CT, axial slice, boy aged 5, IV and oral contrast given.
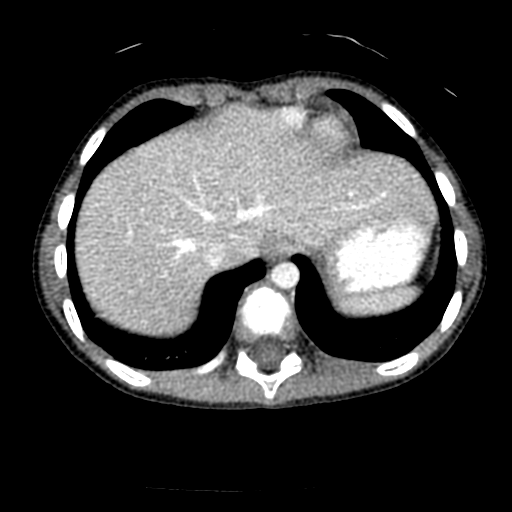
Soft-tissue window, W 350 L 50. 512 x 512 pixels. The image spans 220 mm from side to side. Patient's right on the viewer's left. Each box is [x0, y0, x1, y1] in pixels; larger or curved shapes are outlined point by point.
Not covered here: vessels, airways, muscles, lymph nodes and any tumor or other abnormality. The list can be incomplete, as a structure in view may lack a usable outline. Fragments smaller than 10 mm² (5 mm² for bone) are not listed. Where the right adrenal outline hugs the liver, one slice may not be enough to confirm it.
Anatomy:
[{"structure": "spinal canal", "location": ["outline 262,338 273,338 278,340 283,345 284,348 283,357 279,363 268,369 256,363 253,360 250,351 252,344"]},
{"structure": "right lung", "location": ["outline 72,272 91,316 113,334 120,338 139,344 150,352 145,354 140,361 127,361 115,355 90,336 82,323 74,300 72,287 73,282 71,278", "outline 154,100 178,104 188,108 189,114 180,122 124,149 104,164 81,191 86,167 112,128 137,107", "outline 254,261 261,264 263,273 243,287 235,304 231,327 226,339 208,359 195,361 189,357 182,340 200,319 208,284 215,277"]},
{"structure": "left lung", "location": ["outline 442,207 451,227 455,267 451,294 435,326 409,349 386,359 337,355 322,348 305,330 298,316 296,293 301,270 296,258 303,258 312,267 329,308 339,319 354,325 387,320 417,304 436,278 443,244", "outline 335,91 350,92 364,99 382,112 407,135 417,146 433,184 405,156 364,144 354,117 342,103 332,96"]},
{"structure": "heart", "location": ["outline 283,107 300,107 328,112 334,115 345,127 348,132 348,136 345,140 340,142 326,143 304,128 283,118 277,112 278,109"]},
{"structure": "esophagus", "location": ["[266, 236, 293, 254]"]},
{"structure": "liver", "location": ["outline 229,102 267,110 282,124 304,134 324,149 377,152 403,159 427,185 438,219 416,207 390,207 346,225 318,247 308,247 288,233 273,231 263,238 261,250 256,255 213,273 205,280 194,318 183,331 171,336 151,336 128,331 105,320 88,301 76,261 77,220 91,185 107,165 124,153"]},
{"structure": "spleen", "location": ["outline 414,285 420,288 420,293 414,301 400,309 376,315 361,317 351,317 345,315 335,308 331,299 332,296 340,298 369,296"]},
{"structure": "stomach", "location": ["outline 404,208 416,210 433,222 429,246 412,280 374,293 341,294 326,269 326,245 342,231 366,218"]},
{"structure": "skeleton", "location": ["[54, 245, 66, 277]", "[58, 195, 73, 228]", "[63, 299, 82, 339]", "[81, 129, 104, 163]", "outline 107,360 118,362 142,374 150,380 149,383 142,386 137,386 127,382 108,367 106,364", "[198, 359, 220, 373]", "outline 242,351 256,365 255,368 257,372 266,376 270,376 277,373 281,369 280,365 282,361 292,353 294,353 300,359 300,369 285,378 277,386 275,392 270,398 265,395 263,387 257,381 250,377 242,375 236,367 238,356", "outline 262,287 278,293 287,304 289,311 285,315 278,332 254,332 244,322 243,308 248,297 255,290", "outline 411,353 417,354 417,360 409,369 395,375 383,375 378,372 377,369 381,365", "[383, 104, 414, 135]", "[436, 172, 454, 205]", "[441, 292, 461, 331]", "[454, 230, 467, 264]"]},
{"structure": "outer skin contour", "location": ["outline 297,70 330,71 379,90 396,102 445,156 471,199 484,235 486,274 473,312 448,350 429,368 400,385 362,397 277,409 219,410 157,403 117,389 87,368 64,345 47,320 35,291 32,260 36,233 62,172 99,120 122,97 140,86 175,77 250,80"]}]